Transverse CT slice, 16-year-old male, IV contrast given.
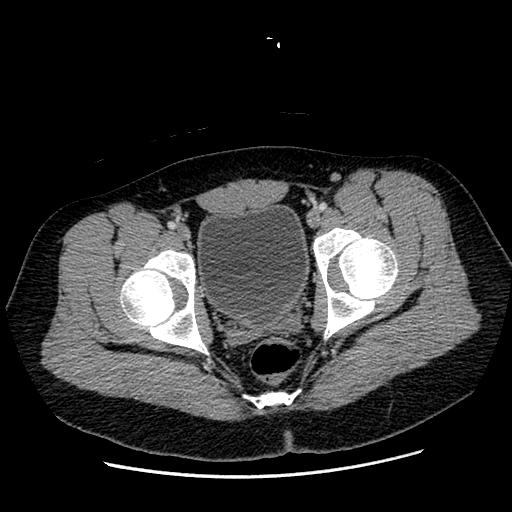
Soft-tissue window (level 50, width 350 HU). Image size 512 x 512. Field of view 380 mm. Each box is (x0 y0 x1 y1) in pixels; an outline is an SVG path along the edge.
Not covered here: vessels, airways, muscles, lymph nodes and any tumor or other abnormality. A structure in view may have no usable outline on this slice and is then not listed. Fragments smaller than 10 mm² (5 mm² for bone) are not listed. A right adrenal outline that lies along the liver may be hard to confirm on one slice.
Anatomy:
Urinary bladder: outline M270 206L290 209L299 222L307 253L305 280L293 303L277 317L269 321L237 318L218 309L206 294L199 272L200 233L210 217L247 213Z
Rectum: (248 335 302 386)
Right femoral head: (120 271 174 325)
Left femoral head: outline M362 239H372L386 245L392 251L397 265V272L391 285L385 292L375 297L366 298L354 295L340 268V258L344 251L351 244Z
Other bones: outline M167 250L187 254L194 264V317L200 339L207 353L155 338L149 330L151 326L163 321L166 322L175 313L183 310L188 301V290L179 278L154 267L148 269L145 266L150 259Z; outline M298 390L299 391L289 404L273 401L269 405H264L261 408H259L250 399L244 397V395H246L258 398L272 392H283L289 396Z; outline M335 228L352 230L359 234L360 238L347 243L327 261L326 281L335 293L343 292L362 301L372 300L374 306L369 313L326 337L324 334L327 325L328 296L317 264L313 244L316 238Z
Skin surface: outline M254 146H295L351 157L421 156L446 168L466 188L511 259L510 293L499 332L471 392L437 417L380 443L352 451L285 455L232 465H211L149 455L66 424L50 407L32 379L8 318V300L28 247L39 228L54 212L71 202L103 194L180 160Z